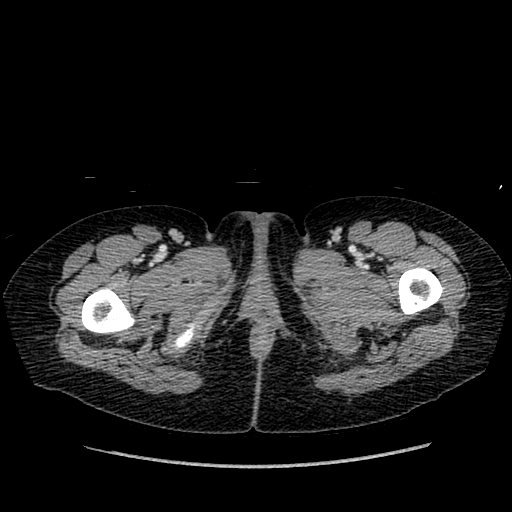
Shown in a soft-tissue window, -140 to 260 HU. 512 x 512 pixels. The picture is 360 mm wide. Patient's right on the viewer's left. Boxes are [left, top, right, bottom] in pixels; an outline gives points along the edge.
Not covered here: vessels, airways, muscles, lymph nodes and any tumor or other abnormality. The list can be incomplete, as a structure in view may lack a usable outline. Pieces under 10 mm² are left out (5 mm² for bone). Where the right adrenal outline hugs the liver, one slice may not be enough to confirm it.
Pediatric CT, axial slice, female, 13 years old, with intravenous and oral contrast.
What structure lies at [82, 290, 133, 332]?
Right proximal femur.
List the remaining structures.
Other bones: [176, 325, 193, 346]; [397, 267, 442, 314]
Outer skin contour: outline 350,196 400,196 438,208 475,231 509,270 510,295 501,326 487,363 474,378 404,415 360,427 314,433 187,433 119,419 66,395 46,391 31,377 10,326 4,290 24,260 70,224 105,210 144,204 182,208 210,224 237,211 278,212 298,221 320,204